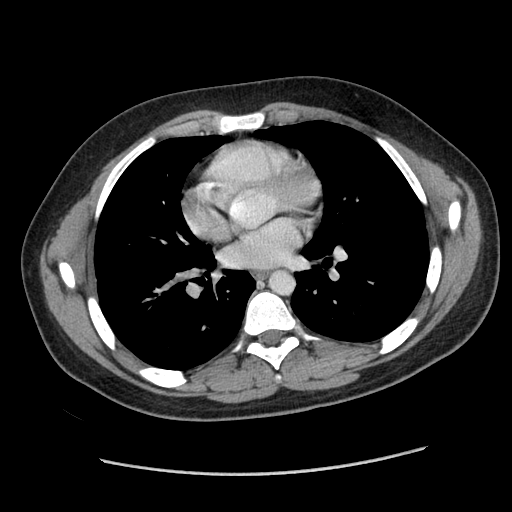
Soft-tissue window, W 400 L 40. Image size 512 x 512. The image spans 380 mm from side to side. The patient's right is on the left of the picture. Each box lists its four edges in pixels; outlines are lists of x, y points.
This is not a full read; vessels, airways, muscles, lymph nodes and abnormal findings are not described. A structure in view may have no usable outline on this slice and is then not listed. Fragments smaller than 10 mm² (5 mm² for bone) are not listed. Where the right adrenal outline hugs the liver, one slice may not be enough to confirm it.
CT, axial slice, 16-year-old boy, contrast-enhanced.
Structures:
[{"structure": "right lung", "location": ["outline (194, 136) (221, 136) (224, 139) (187, 172) (179, 192) (183, 219) (189, 231) (209, 247) (215, 266) (211, 270) (190, 267) (177, 271) (161, 285) (154, 285) (152, 294) (141, 302) (155, 300) (179, 282) (185, 284) (185, 293) (196, 300) (204, 289) (196, 281) (199, 278) (209, 281) (217, 299) (216, 285) (227, 276) (227, 270) (243, 270) (255, 281) (255, 288) (247, 298) (237, 332) (220, 351) (192, 367) (167, 369) (141, 359) (114, 332) (100, 305) (94, 245) (104, 205) (124, 171) (157, 144) (170, 138) with a hole (176, 229) (188, 240) (188, 246) (178, 240) with a hole (149, 235) (161, 237) (168, 243) (165, 246) with a hole (204, 323) (210, 328) (201, 332) (199, 329)"]},
{"structure": "heart", "location": ["outline (243, 140) (258, 140) (299, 153) (315, 172) (322, 191) (321, 213) (301, 249) (290, 260) (267, 268) (236, 266) (212, 254) (192, 234) (183, 211) (188, 190) (215, 152) (222, 146)"]},
{"structure": "esophagus", "location": ["left=254, top=270, right=268, bottom=281"]},
{"structure": "left lung", "location": ["outline (315, 120) (346, 126) (372, 140) (401, 173) (423, 212) (428, 258) (419, 298) (398, 325) (368, 341) (347, 341) (324, 335) (306, 325) (292, 308) (296, 275) (318, 266) (331, 281) (336, 282) (340, 278) (336, 266) (348, 258) (348, 252) (342, 243) (338, 243) (329, 254) (316, 259) (302, 253) (314, 237) (324, 214) (322, 180) (301, 150) (275, 139) (259, 137) (257, 131)", "left=322, top=258, right=331, bottom=267"]},
{"structure": "spinal canal", "location": ["outline (269, 330) (277, 330) (280, 334) (279, 339) (273, 344) (267, 343) (261, 338) (261, 335)"]},
{"structure": "skeleton", "location": ["outline (61, 263) (66, 263) (71, 268) (74, 277) (73, 286) (69, 286) (64, 281) (60, 271)", "outline (91, 299) (94, 300) (97, 304) (113, 334) (113, 347) (107, 345) (101, 338) (92, 321) (88, 306) (88, 302)", "outline (150, 138) (154, 140) (153, 142) (147, 148) (139, 153) (121, 172) (110, 189) (101, 209) (97, 214) (96, 207) (98, 200) (112, 170) (130, 152)", "outline (148, 368) (178, 371) (185, 381) (178, 386) (172, 387) (158, 385) (142, 375) (141, 372)", "outline (258, 113) (262, 114) (263, 118) (259, 126) (255, 128) (237, 128) (229, 131) (222, 131) (220, 128) (220, 120) (223, 117) (240, 117)", "left=236, top=345, right=239, bottom=349", "outline (262, 292) (273, 294) (282, 301) (289, 315) (295, 322) (290, 329) (269, 328) (256, 334) (248, 333) (244, 329) (246, 325) (249, 304) (253, 298)", "outline (289, 337) (296, 338) (298, 344) (284, 356) (277, 369) (267, 360) (254, 353) (250, 353) (247, 350) (248, 347) (254, 343) (257, 343) (264, 348) (276, 348) (279, 347)", "left=305, top=335, right=314, bottom=339", "outline (378, 139) (383, 140) (389, 144) (406, 163) (423, 190) (425, 196) (424, 202) (416, 194) (401, 169) (380, 144)", "outline (409, 319) (413, 319) (416, 321) (415, 327) (411, 333) (399, 345) (385, 353) (382, 353) (381, 350) (383, 347) (383, 339)", "outline (435, 248) (437, 248) (441, 256) (441, 267) (437, 284) (432, 291) (426, 279) (432, 252)", "outline (454, 202) (457, 202) (459, 204) (460, 216) (457, 225) (454, 228) (452, 228) (449, 223) (448, 212) (450, 206)"]},
{"structure": "outer skin contour", "location": ["outline (292, 76) (335, 78) (387, 96) (449, 141) (480, 171) (493, 197) (499, 230) (497, 286) (480, 325) (453, 352) (394, 385) (348, 401) (271, 417) (228, 421) (182, 421) (155, 417) (116, 403) (70, 376) (54, 360) (40, 335) (24, 289) (20, 261) (30, 223) (70, 157) (106, 122) (152, 98) (185, 90)"]}]